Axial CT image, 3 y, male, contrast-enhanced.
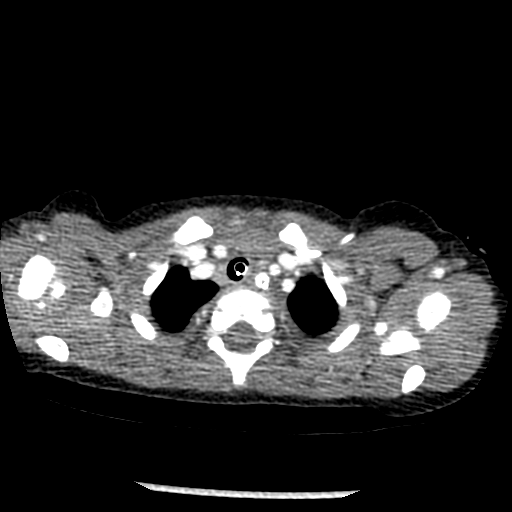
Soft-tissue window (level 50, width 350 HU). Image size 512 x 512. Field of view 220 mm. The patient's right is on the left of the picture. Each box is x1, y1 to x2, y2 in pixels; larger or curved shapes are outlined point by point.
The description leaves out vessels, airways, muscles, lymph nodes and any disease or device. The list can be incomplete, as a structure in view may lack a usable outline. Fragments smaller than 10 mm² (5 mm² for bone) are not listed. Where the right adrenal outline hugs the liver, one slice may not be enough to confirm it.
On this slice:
Right lung: outline [175, 268, 185, 270, 193, 282, 211, 282, 216, 286, 216, 289, 208, 299, 195, 308, 180, 329, 172, 331, 159, 321, 154, 311, 152, 300, 169, 272]
Vertebral canal: outline [239, 322, 249, 324, 254, 329, 256, 336, 253, 345, 244, 350, 235, 350, 231, 348, 227, 344, 225, 337, 227, 329, 231, 325]
Esophagus: x1=249 y1=266 x2=271 y2=291
Left lung: outline [305, 278, 314, 278, 322, 283, 328, 290, 335, 304, 335, 319, 332, 324, 325, 330, 317, 333, 311, 333, 303, 329, 293, 317, 288, 305, 290, 295]
Bone: outline [36, 255, 40, 255, 46, 258, 54, 266, 54, 276, 47, 279, 47, 285, 43, 293, 39, 297, 34, 299, 25, 299, 18, 294, 18, 286, 20, 284, 23, 269, 30, 259]; outline [44, 336, 54, 336, 61, 339, 65, 343, 68, 351, 68, 355, 65, 360, 61, 361, 56, 359, 45, 352, 40, 347, 36, 340]; x1=51 y1=281 x2=65 y2=297; x1=90 y1=289 x2=112 y2=316; x1=131 y1=313 x2=155 y2=339; x1=143 y1=263 x2=167 y2=295; outline [193, 216, 199, 217, 210, 226, 212, 229, 212, 233, 207, 237, 200, 238, 186, 244, 178, 243, 174, 240, 174, 234, 189, 218]; outline [240, 289, 260, 294, 268, 301, 269, 307, 262, 309, 261, 312, 263, 314, 270, 313, 274, 325, 269, 331, 260, 331, 244, 319, 239, 319, 225, 331, 216, 334, 226, 350, 237, 354, 251, 354, 260, 342, 271, 339, 269, 350, 251, 365, 245, 373, 243, 382, 237, 384, 234, 383, 230, 368, 209, 347, 208, 342, 214, 334, 210, 330, 213, 312, 216, 309, 219, 312, 222, 310, 218, 307, 219, 300, 223, 296]; x1=279 y1=223 x2=307 y2=248; x1=322 y1=263 x2=346 y2=306; x1=328 y1=324 x2=359 y2=352; x1=375 y1=323 x2=386 y2=334; outline [398, 330, 405, 330, 409, 332, 414, 338, 418, 340, 419, 348, 401, 353, 382, 353, 380, 349, 382, 344, 385, 341, 389, 340, 388, 338, 393, 332]; x1=402 y1=365 x2=425 y2=392; outline [436, 292, 441, 293, 449, 300, 449, 310, 444, 319, 440, 321, 432, 329, 426, 330, 420, 325, 418, 320, 418, 308, 426, 296]
Body surface (skin): outline [71, 191, 87, 194, 112, 214, 161, 200, 210, 194, 282, 196, 314, 202, 341, 212, 354, 212, 382, 202, 410, 204, 478, 255, 500, 287, 506, 308, 495, 344, 481, 375, 464, 396, 435, 411, 410, 417, 393, 417, 351, 407, 218, 405, 177, 401, 97, 389, 41, 373, 31, 368, 22, 357, 1, 305, 4, 301, 0, 281, 1, 223]